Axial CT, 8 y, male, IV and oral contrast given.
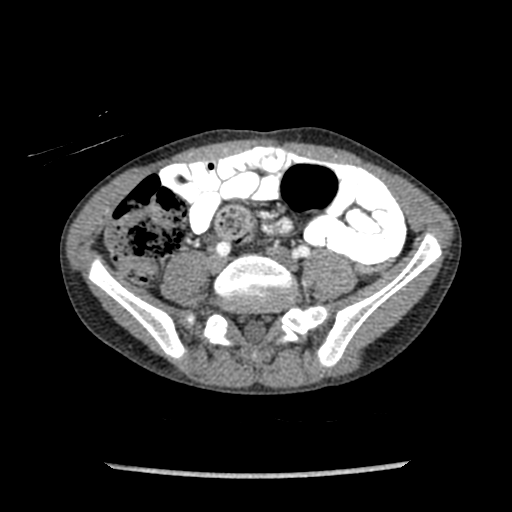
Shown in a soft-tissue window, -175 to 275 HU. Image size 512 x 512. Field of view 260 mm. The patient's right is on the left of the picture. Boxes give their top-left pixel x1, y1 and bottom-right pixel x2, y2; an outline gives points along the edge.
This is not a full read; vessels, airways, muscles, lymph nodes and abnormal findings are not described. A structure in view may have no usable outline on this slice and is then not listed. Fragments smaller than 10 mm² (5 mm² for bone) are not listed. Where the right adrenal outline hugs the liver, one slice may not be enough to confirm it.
Anatomy:
| Organ or tissue | Where |
|---|---|
| Small intestine | outline [255, 147, 284, 150, 307, 158, 289, 163, 280, 170, 271, 205, 277, 217, 299, 226, 297, 235, 284, 242, 263, 240, 258, 233, 259, 221, 254, 208, 246, 200, 220, 203, 209, 216, 204, 234, 196, 234, 192, 231, 186, 202, 164, 184, 161, 168, 230, 156]; outline [332, 162, 372, 175, 391, 194, 406, 231, 404, 243, 396, 255, 353, 261, 302, 243, 307, 226, 327, 211, 342, 193, 342, 178]; 35.2 cm² |
| Large intestine | outline [153, 171, 157, 171, 162, 184, 183, 201, 190, 233, 185, 246, 165, 260, 156, 281, 145, 284, 126, 277, 114, 266, 103, 238, 110, 213, 143, 176]; x1=211 y1=204 x2=255 y2=243; outline [304, 162, 326, 164, 339, 178, 339, 188, 335, 198, 324, 209, 314, 212, 301, 212, 292, 210, 281, 202, 278, 184, 282, 174, 289, 166]; x1=358 y1=262 x2=386 y2=277; 27.8 cm² |
| Bones | outline [96, 260, 99, 260, 107, 272, 125, 289, 166, 313, 171, 319, 177, 337, 184, 349, 179, 357, 176, 358, 167, 354, 156, 339, 127, 309, 89, 278, 92, 264]; x1=204 y1=315 x2=228 y2=345; x1=214 y1=256 x2=291 y2=295; x1=281 y1=306 x2=327 y2=340; outline [427, 234, 436, 239, 441, 252, 439, 256, 377, 306, 354, 332, 339, 359, 332, 365, 324, 365, 320, 361, 318, 350, 326, 341, 334, 326, 337, 313, 386, 287, 411, 263] |
| Skin surface | outline [293, 127, 330, 130, 366, 146, 427, 186, 452, 212, 460, 233, 457, 269, 443, 301, 419, 336, 387, 364, 354, 381, 308, 392, 264, 396, 219, 393, 171, 381, 140, 367, 95, 336, 70, 301, 60, 263, 62, 233, 81, 199, 114, 170, 175, 140, 217, 129] |